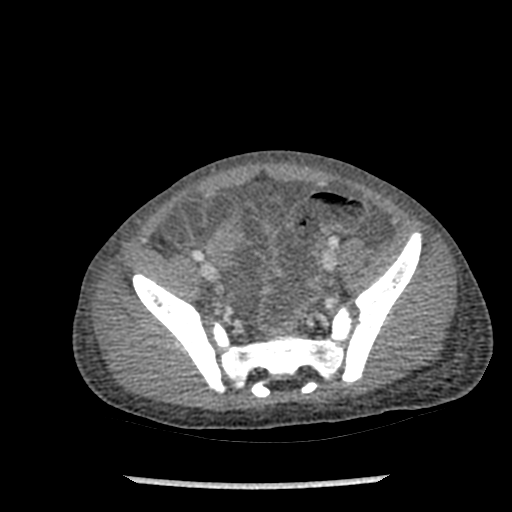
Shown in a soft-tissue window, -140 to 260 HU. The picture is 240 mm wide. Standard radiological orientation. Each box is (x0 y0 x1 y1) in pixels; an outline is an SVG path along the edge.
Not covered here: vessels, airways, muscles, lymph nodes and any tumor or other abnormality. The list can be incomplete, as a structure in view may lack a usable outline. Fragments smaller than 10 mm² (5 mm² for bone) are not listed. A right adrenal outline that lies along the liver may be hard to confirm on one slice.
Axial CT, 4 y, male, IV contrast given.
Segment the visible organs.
| Organ or tissue | Where |
|---|---|
| Large bowel | outline M316 190L338 191L357 196L368 204L367 214L353 232L343 234L334 231L323 238L320 266L314 274L300 278L280 273L270 254L274 235L295 206L308 193Z |
| Rectum | (260 277 312 332) |
| Bone | outline M137 274L155 282L192 306L198 313L207 340L214 350L215 360L220 371V380L224 387L223 391H217L210 387L179 340L141 301L133 285V278Z; (213 323 228 347); outline M289 337L335 342L343 353L340 364L328 377L310 364L300 365L297 368L300 379H270L263 383L262 385L269 391L264 397L255 395L251 389L270 376V372L265 367L255 366L249 369L242 380L243 384L238 386L236 383L239 380L232 378L222 365V355L231 347H244Z; (301 382 316 393); (331 308 351 340); outline M416 232L420 235V252L414 272L387 313L369 350L361 376L354 381L347 382L342 378L346 354L354 330L360 322V309L355 300L387 271Z |
| Body surface (skin) | outline M260 150L309 152L356 166L412 197L445 228L481 290L492 327V346L487 363L476 383L465 394L433 407L350 421L261 431H224L183 429L150 421L109 405L90 389L74 358L72 326L82 281L96 253L137 209L183 176L216 160Z |